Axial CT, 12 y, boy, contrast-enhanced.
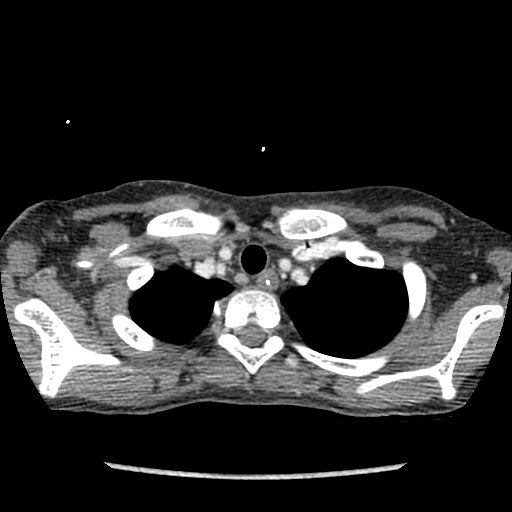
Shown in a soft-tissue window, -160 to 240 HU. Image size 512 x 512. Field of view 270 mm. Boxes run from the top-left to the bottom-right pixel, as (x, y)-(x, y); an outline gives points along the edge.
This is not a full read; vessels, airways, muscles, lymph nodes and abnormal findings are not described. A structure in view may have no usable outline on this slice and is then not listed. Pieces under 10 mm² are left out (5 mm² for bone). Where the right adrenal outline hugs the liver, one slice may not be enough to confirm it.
On this slice:
Spinal canal: (240, 324)-(264, 344)
Right lung: outline (173, 268) (180, 268) (204, 280) (222, 280) (231, 287) (228, 293) (213, 301) (203, 328) (182, 343) (162, 339) (148, 332) (135, 321) (130, 310) (130, 303) (136, 293) (155, 274) (169, 272)
Left lung: outline (337, 258) (360, 268) (394, 272) (403, 280) (407, 293) (407, 310) (396, 333) (380, 347) (356, 357) (329, 355) (312, 348) (302, 338) (282, 303) (285, 292) (305, 286) (318, 270)
Esophagus: (258, 270)-(278, 289)
Bones: outline (32, 299) (43, 302) (62, 321) (82, 347) (96, 353) (108, 354) (119, 362) (106, 365) (75, 365) (63, 378) (54, 395) (41, 392) (43, 368) (40, 337) (31, 326) (20, 322) (14, 311) (18, 304); outline (117, 315) (125, 316) (150, 336) (152, 339) (151, 348) (147, 350) (139, 350) (131, 346) (121, 338) (113, 326) (113, 318); (127, 269)-(153, 289); (147, 209)-(219, 236); outline (223, 334) (230, 334) (235, 336) (243, 346) (250, 349) (263, 348) (264, 344) (272, 336) (277, 336) (280, 338) (283, 345) (279, 350) (272, 354) (262, 363) (254, 372) (251, 372) (241, 361) (218, 342) (218, 339); (225, 291)-(279, 328); (280, 209)-(345, 239); outline (297, 346) (308, 348) (320, 354) (334, 358) (347, 360) (383, 358) (385, 361) (381, 366) (369, 373) (358, 376) (346, 375) (323, 368) (316, 363) (310, 361) (302, 355); (346, 249)-(383, 267); outline (479, 305) (499, 305) (503, 311) (498, 318) (489, 318) (482, 321) (468, 338) (453, 365) (451, 383) (455, 391) (450, 398) (443, 397) (439, 380) (430, 375) (401, 378) (389, 381) (367, 391) (358, 391) (361, 385) (380, 376) (420, 370) (438, 364) (453, 347) (461, 319) (468, 311); (403, 263)-(425, 317)
Skin surface: outline (148, 179) (188, 182) (242, 195) (399, 186) (434, 196) (509, 233) (510, 301) (491, 355) (471, 393) (460, 406) (442, 414) (370, 418) (294, 405) (214, 402) (195, 403) (149, 415) (103, 416) (54, 408) (44, 399) (24, 364) (1, 301) (1, 232) (20, 213) (38, 202) (72, 198)